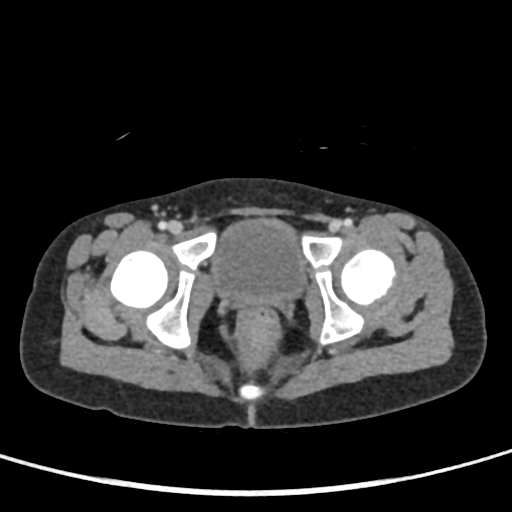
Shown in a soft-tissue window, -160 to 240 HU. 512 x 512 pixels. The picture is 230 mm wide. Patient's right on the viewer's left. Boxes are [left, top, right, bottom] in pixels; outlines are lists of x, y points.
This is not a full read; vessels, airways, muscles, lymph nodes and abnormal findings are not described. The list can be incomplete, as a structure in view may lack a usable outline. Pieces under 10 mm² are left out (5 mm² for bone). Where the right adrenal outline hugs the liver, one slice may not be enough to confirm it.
Axial CT, 4 y, female, contrast given.
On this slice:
Urinary bladder at outline 260,218 284,222 297,233 307,277 307,287 301,296 272,298 221,294 217,291 213,259 222,232 236,222. The rectum is at [234, 305, 281, 370]. Right femoral head: outline 134,250 152,252 161,259 167,271 165,291 149,307 140,308 126,305 116,299 110,291 111,279 118,264 128,253. The left femoral head is at [341, 249, 396, 304]. Other bones: outline 182,271 192,274 193,280 189,291 186,311 189,344 185,347 178,348 162,342 148,327 147,318 176,296 180,272; outline 207,233 213,233 215,235 214,248 211,254 199,261 194,269 182,263 175,253 173,247 177,244; [242, 386, 259, 397]; [302, 236, 341, 267]; outline 325,271 328,271 331,274 331,288 335,296 358,314 363,319 363,323 358,332 348,337 337,341 322,343 320,339 326,316 324,300 316,274 318,272. The skin surface is at outline 230,177 288,180 374,200 412,212 440,229 466,261 483,303 486,346 481,364 472,378 456,391 415,407 334,427 297,432 245,429 189,431 140,425 106,413 72,407 35,387 27,377 20,358 21,325 36,269 57,235 73,221 91,212.